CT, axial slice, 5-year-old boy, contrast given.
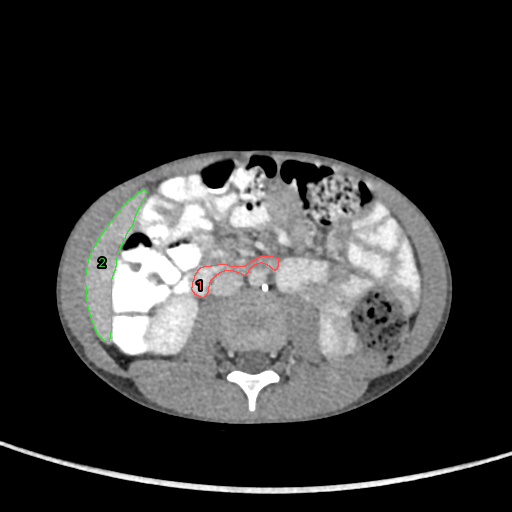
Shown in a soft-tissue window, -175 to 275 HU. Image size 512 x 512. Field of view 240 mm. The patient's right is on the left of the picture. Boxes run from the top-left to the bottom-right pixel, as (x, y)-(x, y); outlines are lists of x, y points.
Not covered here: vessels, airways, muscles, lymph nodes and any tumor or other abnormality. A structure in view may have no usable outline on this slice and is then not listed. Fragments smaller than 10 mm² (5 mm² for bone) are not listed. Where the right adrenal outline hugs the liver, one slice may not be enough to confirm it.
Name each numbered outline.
1: duodenum
2: liver
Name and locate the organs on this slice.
Liver: outline (142, 190) (146, 191) (145, 197) (116, 258) (116, 266) (111, 279) (111, 331) (109, 341) (105, 341) (97, 334) (87, 306) (85, 286) (87, 262) (98, 238) (116, 213) (130, 198); 7.7 cm²
Duodenum: outline (260, 256) (273, 256) (278, 258) (279, 261) (277, 268) (274, 270) (268, 265) (261, 262) (252, 266) (245, 275) (232, 270) (222, 271) (210, 281) (208, 292) (204, 297) (200, 297) (194, 294) (191, 289) (194, 275) (200, 267) (217, 264) (227, 264) (230, 266) (244, 266) (250, 261); 2.4 cm²
Small intestine: (173, 270)-(194, 293); outline (274, 180) (291, 188) (300, 214) (325, 230) (355, 218) (377, 202) (384, 205) (402, 227) (418, 269) (420, 296) (415, 313) (410, 316) (401, 298) (383, 283) (368, 287) (347, 312) (347, 324) (362, 350) (350, 356) (328, 357) (322, 355) (318, 347) (318, 308) (299, 293) (279, 291) (275, 284) (281, 258) (324, 255) (327, 235) (322, 229) (297, 247) (280, 245) (268, 230) (245, 231) (234, 240) (235, 257) (230, 263) (200, 265) (203, 255) (197, 234) (214, 234) (226, 216) (215, 207) (214, 198) (234, 192) (240, 202) (261, 201) (268, 195); 35.8 cm²
Large intestine: outline (250, 152) (332, 164) (366, 180) (377, 199) (355, 216) (322, 227) (302, 214) (292, 187) (275, 178) (262, 199) (240, 201) (235, 191) (216, 195) (212, 204) (224, 216) (213, 232) (198, 231) (195, 234) (201, 253) (199, 263) (177, 280) (171, 293) (154, 310) (143, 337) (146, 351) (136, 355) (122, 353) (111, 336) (113, 277) (120, 251) (148, 192) (168, 176) (191, 172) (222, 156); outline (378, 285) (387, 288) (401, 301) (408, 321) (408, 336) (405, 345) (390, 364) (385, 363) (375, 349) (365, 349) (349, 324) (350, 311) (366, 291); 47.4 cm²
Right kidney: outline (184, 293) (193, 294) (198, 300) (195, 321) (186, 341) (178, 352) (170, 355) (157, 355) (149, 352) (146, 348) (145, 337) (155, 311) (170, 296); 5.3 cm²
Bones: outline (266, 370) (271, 370) (276, 373) (279, 379) (276, 382) (266, 384) (260, 389) (255, 398) (255, 408) (251, 411) (249, 409) (248, 396) (246, 393) (237, 383) (228, 380) (227, 376) (233, 371) (241, 371) (253, 375) (259, 374)
Skin surface: outline (217, 149) (287, 149) (334, 157) (390, 184) (422, 212) (435, 230) (447, 257) (451, 302) (438, 342) (413, 373) (381, 396) (338, 415) (290, 423) (236, 425) (197, 421) (148, 408) (114, 389) (83, 362) (64, 331) (56, 297) (60, 258) (74, 225) (96, 199) (120, 183) (166, 162)